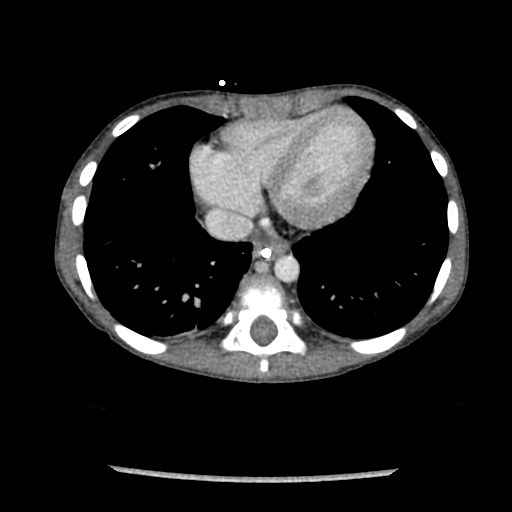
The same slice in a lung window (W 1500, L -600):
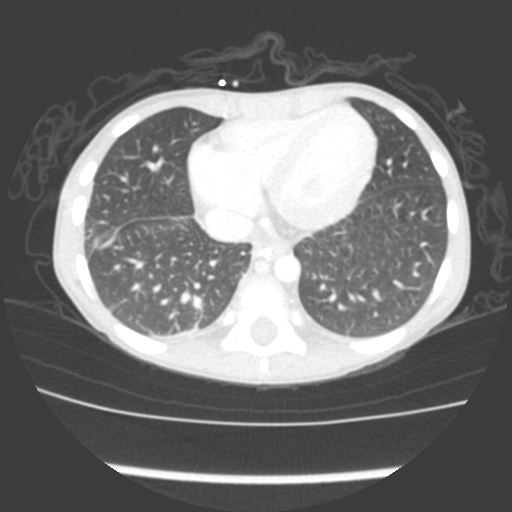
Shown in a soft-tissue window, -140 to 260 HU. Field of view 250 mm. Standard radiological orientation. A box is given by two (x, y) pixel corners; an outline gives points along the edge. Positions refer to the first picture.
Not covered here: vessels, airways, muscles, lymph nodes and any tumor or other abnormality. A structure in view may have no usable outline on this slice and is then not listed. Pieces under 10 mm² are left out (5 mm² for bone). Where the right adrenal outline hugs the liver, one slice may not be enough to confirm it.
Axial CT image, boy aged 6, with intravenous and oral contrast.
On this slice:
- Vertebral canal: outline (260, 315) (266, 316) (273, 320) (277, 329) (276, 336) (264, 347) (256, 343) (250, 335) (251, 324)
- Right lung: outline (175, 106) (187, 106) (222, 119) (218, 126) (191, 145) (187, 156) (193, 217) (215, 240) (249, 243) (251, 256) (231, 299) (211, 323) (199, 327) (196, 322) (191, 328) (176, 333) (146, 335) (117, 319) (100, 299) (84, 252) (84, 222) (94, 176) (115, 140) (145, 118) with a hole (159, 159) (162, 164) (156, 170) (147, 166) (149, 161) (155, 163) with a hole (185, 291) (202, 299) (201, 310) (190, 302) (183, 304) (180, 301)
- Left lung: outline (352, 96) (386, 108) (414, 131) (441, 178) (447, 197) (447, 248) (427, 298) (405, 323) (368, 337) (341, 335) (323, 327) (307, 313) (298, 295) (301, 267) (293, 250) (302, 239) (348, 215) (372, 175) (376, 137) (367, 121) (347, 101)
- Heart: outline (337, 103) (353, 110) (373, 136) (373, 153) (367, 176) (359, 197) (345, 214) (316, 229) (297, 227) (272, 213) (261, 215) (240, 227) (227, 228) (204, 211) (196, 199) (190, 178) (190, 151) (199, 140) (237, 120) (293, 119)
- Esophagus: (258, 239)-(278, 259)
- Bone: (72, 196)-(86, 224); (76, 255)-(92, 296); (79, 162)-(96, 185); (113, 116)-(138, 135); outline (119, 325) (161, 344) (164, 347) (164, 350) (162, 352) (152, 354) (145, 353) (136, 349) (126, 342) (118, 334) (116, 331) (116, 327); outline (272, 289) (280, 298) (279, 307) (285, 311) (286, 321) (303, 343) (303, 351) (283, 350) (275, 353) (254, 354) (244, 350) (229, 350) (225, 348) (223, 342) (239, 321) (239, 313) (248, 308) (248, 305) (244, 303) (245, 295) (250, 290) (256, 290) (262, 295) (271, 292) with a hole (260, 314) (271, 318) (278, 329) (276, 338) (263, 348) (255, 343) (249, 334) (251, 322); (226, 314)-(231, 321); (260, 361)-(267, 371); (294, 315)-(298, 323); outline (400, 329) (402, 329) (404, 332) (401, 338) (389, 348) (383, 351) (368, 354) (360, 353) (353, 347) (353, 344) (357, 342) (378, 338); (396, 109)-(415, 127); (431, 152)-(447, 175); (432, 260)-(450, 299); (448, 201)-(458, 232)
- Body surface (skin): outline (322, 84) (353, 86) (396, 102) (429, 131) (447, 155) (463, 200) (469, 244) (467, 277) (451, 310) (414, 341) (376, 361) (333, 377) (297, 383) (244, 383) (179, 371) (131, 353) (99, 329) (64, 288) (54, 261) (56, 222) (62, 192) (86, 149) (127, 110) (160, 96) (192, 90) (278, 92)